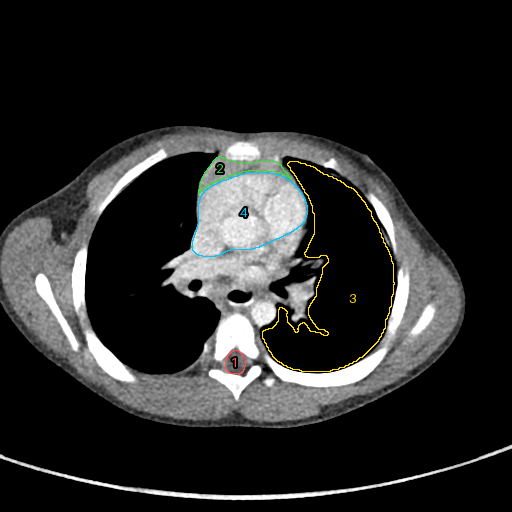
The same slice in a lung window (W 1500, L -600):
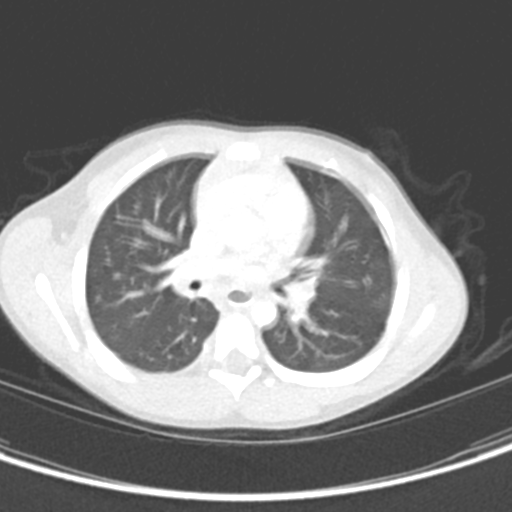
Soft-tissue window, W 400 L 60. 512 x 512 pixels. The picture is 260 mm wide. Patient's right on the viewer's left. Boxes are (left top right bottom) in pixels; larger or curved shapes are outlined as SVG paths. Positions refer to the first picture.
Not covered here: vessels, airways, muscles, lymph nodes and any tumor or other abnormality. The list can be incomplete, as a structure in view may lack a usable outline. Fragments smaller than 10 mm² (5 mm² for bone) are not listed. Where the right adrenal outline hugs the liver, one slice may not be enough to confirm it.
Axial CT image, 4-year-old male, contrast given.
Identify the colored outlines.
1: spinal canal
2: thymus
3: left lung
4: heart
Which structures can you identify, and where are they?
| Structure | Location |
|---|---|
| Right lung | outline M192 154H204L211 159L193 189L195 221L189 245L155 269L169 271L159 283L160 289L170 286L190 300L205 298L219 316L198 355L189 364L175 371H145L123 361L94 328L86 303L88 251L104 212L131 184L162 162Z; about 48.5 cm² on this slice |
| Heart | outline M248 172L274 173L290 180L305 199V220L293 231L259 247L231 249L215 256L196 254L191 246L198 223L201 194L222 180Z; about 18.8 cm² on this slice |
| Thymus | outline M218 156L228 160L246 163L261 160H273L281 165L291 179L281 173L274 171L249 170L235 173L215 181L198 193L200 181L204 172L212 161Z; about 3.2 cm² on this slice |
| Esophagus | (221 287 256 307); about 1.5 cm² on this slice |
| Spinal canal | (225 350 245 374) |
| Left lung | outline M289 161L313 166L353 188L371 211L393 263V294L381 336L362 357L330 371H301L287 367L272 356L262 338V331L271 328L278 320L279 307L287 311V321L296 332L298 325L304 322L311 331L328 333L318 329L308 315L322 267L328 259L325 255L307 257L304 254L314 233V214L308 196L287 165Z; about 39.2 cm² on this slice |
| Skeleton | outline M39 274H43L46 277L50 285L51 292L55 302L78 344L75 350L72 347L68 337L52 310L36 289L35 279Z; (71 248 86 310); outline M86 332L92 333L101 344L122 364L133 377L132 381L118 379L110 375L99 365L89 350Z; outline M160 150L164 151V157L156 161L135 176L124 185L100 211L98 209L114 186L128 171Z; outline M253 366H258L260 368V372L244 387L239 393L237 399L224 384L213 378L209 374L211 370H219L224 373L244 377Z; (214 314 258 360); (227 142 259 159); outline M384 347L386 350L383 357L369 373L357 381L338 386H307L295 382L285 381L275 373L266 358H270L275 363L288 370L321 374L347 368Z; (324 159 335 167); outline M371 195L382 204L389 214L393 226L395 248L386 228L380 220L374 205L370 199Z; outline M400 270L403 272L404 275L407 273L408 276V295L400 322L395 329L394 333L391 334L389 331V324L392 318V309L396 296V290L398 287V274Z; (411 305 434 335) |
| Outer skin contour | outline M173 125L305 132L335 140L371 158L390 177L445 250L461 278L465 294L463 321L444 353L416 377L370 403L324 421L285 428L189 427L147 420L107 402L43 356L1 312V228L62 187L117 142L140 132Z |